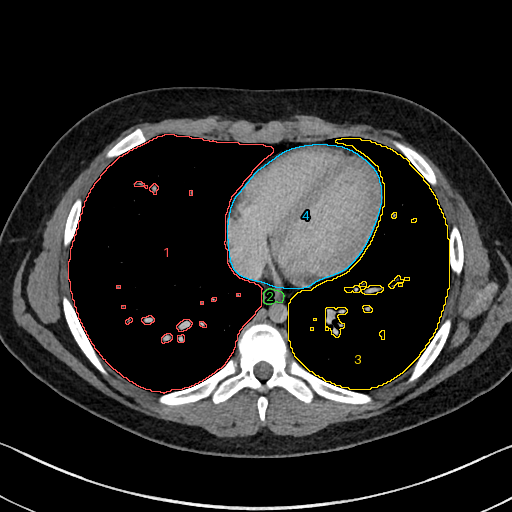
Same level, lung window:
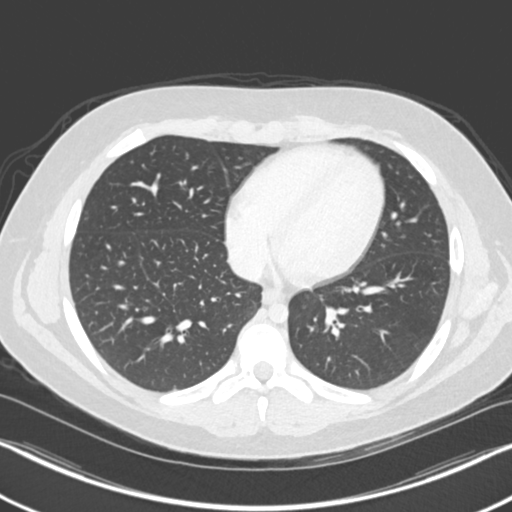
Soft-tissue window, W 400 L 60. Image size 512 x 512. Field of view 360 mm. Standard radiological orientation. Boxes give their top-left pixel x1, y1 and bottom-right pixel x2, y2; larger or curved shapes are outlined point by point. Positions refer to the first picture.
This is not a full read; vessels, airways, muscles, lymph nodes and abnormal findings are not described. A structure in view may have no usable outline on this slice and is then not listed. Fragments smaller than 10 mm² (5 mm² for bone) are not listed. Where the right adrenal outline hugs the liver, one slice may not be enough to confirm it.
Transverse CT slice, boy aged 13, with contrast.
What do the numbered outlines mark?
1: right lung
2: esophagus
3: left lung
4: heart
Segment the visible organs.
Vertebral canal at x1=254 y1=361 x2=272 y2=379. The right lung is at outline [164, 134, 217, 142, 263, 144, 271, 146, 273, 152, 231, 197, 225, 215, 227, 262, 240, 278, 262, 288, 261, 306, 239, 331, 233, 352, 221, 368, 194, 385, 163, 393, 129, 381, 94, 348, 74, 306, 68, 261, 84, 201, 100, 175, 119, 156] with a hole [154, 183, 158, 187, 155, 194, 149, 189] with a hole [149, 315, 154, 320, 145, 324, 141, 319] with a hole [184, 319, 192, 323, 179, 331, 176, 326] with a hole [167, 333, 172, 338, 163, 343, 161, 338]. The left lung is at outline [341, 138, 370, 140, 406, 158, 435, 195, 445, 218, 449, 239, 449, 288, 433, 336, 402, 373, 370, 389, 349, 389, 325, 381, 294, 356, 288, 340, 290, 299, 301, 290, 310, 290, 348, 271, 370, 243, 382, 213, 384, 184, 378, 167, 351, 145, 335, 142] with a hole [398, 275, 403, 281, 391, 288, 388, 285] with a hole [355, 285, 360, 288, 358, 292, 344, 289] with a hole [370, 285, 379, 285, 383, 289, 375, 294, 361, 291] with a hole [364, 305, 368, 305, 372, 310, 365, 312, 362, 307] with a hole [327, 307, 344, 307, 347, 310, 337, 315, 344, 324, 337, 337, 325, 325]. Heart at outline [312, 144, 336, 145, 352, 150, 376, 171, 381, 185, 381, 204, 365, 246, 347, 268, 303, 288, 275, 287, 239, 275, 230, 262, 227, 239, 229, 212, 235, 196, 258, 169, 276, 156, 291, 148]. Esophagus at x1=263 y1=288 x2=284 y2=304. Bone: outline [77, 201, 79, 201, 80, 203, 79, 216, 72, 237, 67, 243, 65, 243, 64, 232, 66, 222, 72, 207]; outline [64, 299, 67, 300, 72, 307, 79, 324, 103, 371, 100, 370, 90, 360, 76, 341, 66, 319, 64, 312]; outline [138, 129, 140, 130, 144, 138, 144, 141, 134, 145, 117, 155, 108, 155, 108, 153, 113, 147]; outline [230, 361, 234, 365, 234, 371, 221, 378, 206, 396, 201, 397, 195, 401, 183, 404, 170, 405, 161, 401, 161, 398, 163, 396, 185, 390, 200, 384, 223, 369]; outline [261, 324, 272, 327, 281, 336, 285, 346, 285, 366, 283, 369, 287, 375, 305, 385, 311, 393, 310, 400, 308, 402, 303, 401, 281, 385, 268, 386, 267, 382, 274, 372, 273, 366, 265, 360, 260, 360, 254, 364, 252, 370, 254, 377, 260, 384, 259, 387, 244, 386, 225, 400, 215, 403, 214, 394, 220, 386, 242, 371, 240, 365, 242, 355, 239, 344, 243, 335, 252, 326]; x1=257 y1=397 x2=267 y2=419; outline [293, 363, 295, 363, 304, 371, 328, 384, 344, 390, 362, 394, 369, 398, 369, 400, 364, 403, 347, 403, 325, 397, 319, 394, 305, 378, 291, 372]; outline [397, 144, 415, 152, 425, 161, 431, 168, 435, 176, 434, 183, 430, 182, 422, 174]; outline [446, 322, 449, 322, 449, 330, 438, 354, 422, 373, 417, 377, 411, 379, 421, 356, 440, 328]; x1=450 y1=228 x2=463 y2=272. Body surface (skin) at outline [175, 86, 245, 88, 251, 91, 284, 88, 375, 90, 415, 102, 452, 126, 483, 159, 511, 200, 510, 376, 458, 409, 394, 435, 337, 451, 259, 458, 206, 455, 156, 443, 90, 413, 34, 376, 0, 341, 1, 227, 50, 149, 79, 120, 117, 98].